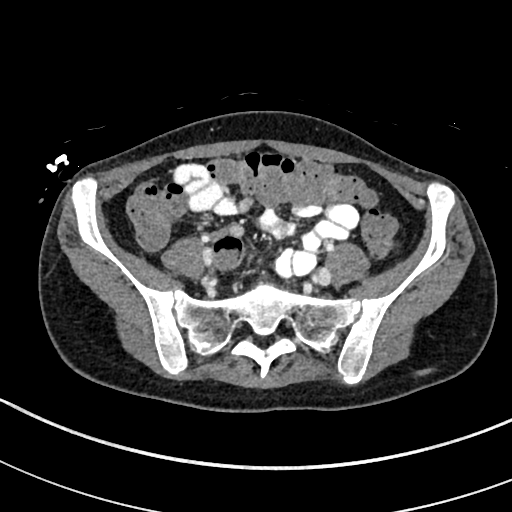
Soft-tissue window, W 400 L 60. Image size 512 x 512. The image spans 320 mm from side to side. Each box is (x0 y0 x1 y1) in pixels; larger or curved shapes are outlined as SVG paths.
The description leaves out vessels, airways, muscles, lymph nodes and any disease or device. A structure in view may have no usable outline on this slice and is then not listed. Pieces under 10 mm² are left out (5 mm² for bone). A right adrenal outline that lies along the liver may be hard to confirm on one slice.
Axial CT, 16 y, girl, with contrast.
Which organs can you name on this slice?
Small bowel and large bowel.
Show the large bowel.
Outline M145 180H153L159 189L168 182H176L185 189L188 199L187 211L170 225L168 243L156 251H146L137 243L133 224L125 207L126 200L135 186Z; outline M253 150L330 162L340 174L360 178L367 188L375 191L379 209L395 216L399 222L390 252L379 260L368 252L360 231L366 210L357 203L293 205L283 202L267 208L253 195H243L237 183L216 182L206 169L205 165L211 159L241 156Z; (212 234 245 271).
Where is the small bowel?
Outline M184 163L202 164L211 180L218 185L226 186L236 199L238 200L248 196L252 197L255 202L249 213L219 215L210 210L191 211L189 195L185 186L174 180L172 175L174 168Z; outline M232 222H236L242 226L243 234L241 236L232 233H224L213 240L210 239L209 236L213 231L223 226H226Z; outline M266 209L274 210L275 214L282 220L295 222L294 234L284 239L275 240L267 231L258 229L254 225L252 219L260 215Z; outline M332 204L352 205L358 211L357 225L344 240L325 238L320 244L315 266L304 275L288 278L278 275L274 270V261L277 256L289 246L301 250L303 248L301 235L310 230L323 215L319 214L312 217L296 215L290 212L291 207Z.
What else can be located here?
Bone: outline M86 179L96 183L98 231L121 265L148 288L162 292L180 290L191 298L205 301L235 298L263 285L324 300L360 302L386 296L410 275L428 249L432 234L428 188L432 184L447 187L453 193V204L445 223L442 253L385 310L375 332L365 370L358 381L347 382L338 367L351 329L349 325L336 331L328 347L316 349L298 337L295 325L287 317L280 319L269 333H258L247 320L239 319L226 342L210 353L198 351L187 329L179 325L186 364L180 371L171 373L160 361L152 320L143 296L120 266L85 242L80 234L72 190L77 182Z; outline M282 339L289 340L294 345V349L292 351L282 353L275 357L270 362L267 372L263 376L261 375V366L253 358L247 355L235 354L233 352L234 348L243 341L250 342L257 348L265 351Z
Body surface (skin): outline M244 110H287L321 118L408 164L442 176L463 195L489 251L497 283L493 327L483 350L464 371L452 379L400 399L359 409L312 411L298 408L267 413H217L109 389L85 379L62 360L48 336L40 310L38 260L50 214L64 183L78 169L165 132L212 116Z